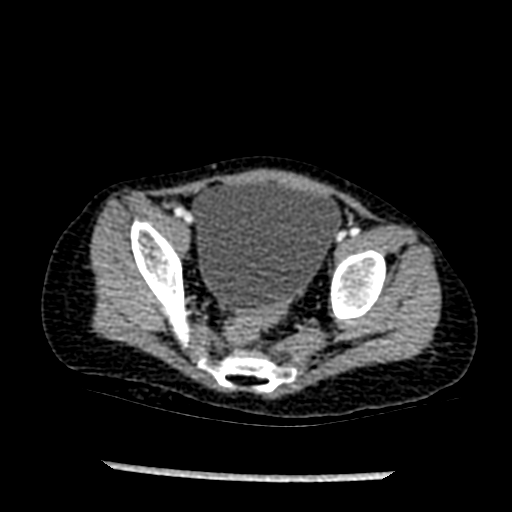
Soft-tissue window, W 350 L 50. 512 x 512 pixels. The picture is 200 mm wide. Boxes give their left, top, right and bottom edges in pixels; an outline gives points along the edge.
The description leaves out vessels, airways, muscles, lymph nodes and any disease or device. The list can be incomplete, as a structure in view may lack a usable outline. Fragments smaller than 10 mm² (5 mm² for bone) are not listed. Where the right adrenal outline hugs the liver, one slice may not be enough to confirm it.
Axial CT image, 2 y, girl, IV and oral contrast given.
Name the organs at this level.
Large intestine, urinary bladder and rectum.
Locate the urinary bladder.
Outline (222, 182) (274, 183) (300, 192) (322, 194) (337, 204) (341, 212) (339, 226) (312, 277) (298, 292) (247, 306) (221, 303) (211, 293) (200, 269) (191, 204) (199, 192); 22.2 cm².
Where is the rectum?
At left=221, top=328, right=260, bottom=347.
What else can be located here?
Large intestine: left=227, top=316, right=276, bottom=331
Bones: outline (136, 221) (149, 224) (167, 242) (179, 260) (183, 288) (183, 310) (185, 312) (184, 322) (188, 335) (186, 344) (175, 331) (165, 306) (152, 291) (137, 266) (131, 238) (132, 226); outline (234, 358) (254, 358) (266, 360) (272, 363) (277, 369) (283, 370) (281, 373) (283, 378) (287, 378) (292, 373) (291, 370) (293, 368) (296, 371) (295, 377) (291, 382) (280, 383) (271, 391) (267, 392) (258, 390) (256, 388) (257, 386) (266, 385) (269, 382) (267, 377) (260, 377) (253, 373) (227, 373) (224, 378) (232, 385) (229, 387) (221, 385) (211, 372) (198, 366) (198, 362) (202, 359) (205, 359) (204, 364) (209, 369) (218, 373) (223, 361); outline (369, 250) (380, 254) (385, 266) (384, 278) (378, 296) (369, 309) (361, 315) (351, 318) (339, 318) (334, 313) (331, 300) (331, 286) (334, 274) (339, 265) (350, 256)
Skin surface: outline (242, 156) (291, 158) (334, 172) (404, 212) (433, 239) (463, 281) (477, 318) (473, 356) (465, 372) (452, 385) (430, 397) (399, 407) (335, 417) (274, 419) (210, 405) (148, 381) (92, 377) (75, 371) (58, 358) (42, 325) (42, 286) (52, 251) (76, 215) (99, 192) (118, 182)